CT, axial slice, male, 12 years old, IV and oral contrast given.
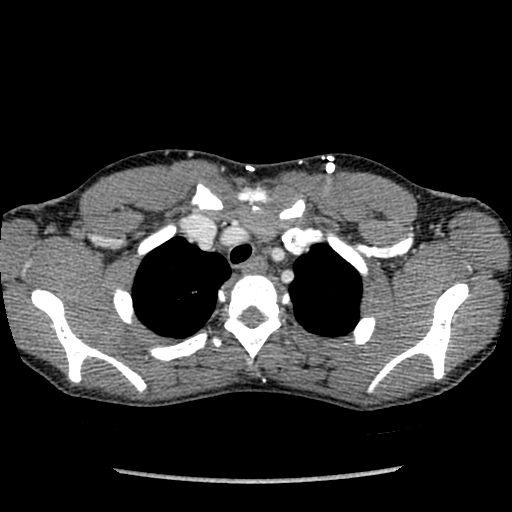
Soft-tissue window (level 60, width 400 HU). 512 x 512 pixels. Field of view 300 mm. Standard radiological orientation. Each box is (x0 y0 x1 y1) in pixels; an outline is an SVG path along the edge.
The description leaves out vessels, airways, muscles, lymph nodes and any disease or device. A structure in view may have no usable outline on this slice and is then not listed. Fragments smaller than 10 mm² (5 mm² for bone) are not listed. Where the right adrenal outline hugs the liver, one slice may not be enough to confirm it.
Structures:
Right lung: outline M174 238H182L202 252L218 254L229 267L228 277L217 288L209 316L188 335L157 332L140 319L134 307L133 291L140 265L153 250Z
Spinal canal: outline M251 306L259 310L262 315L261 322L255 326L246 325L241 318V314L244 309Z
Esophagus: outline M255 256L264 259L267 263V268L265 271L258 274L245 273L243 271V266L247 261Z
Left lung: outline M317 244L327 246L350 265L361 282L357 321L350 330L340 335H322L310 331L294 313V303L290 295V285L296 276L294 265Z
Skeleton: outline M36 290H44L58 298L63 305V315L71 332L88 347L120 362L138 375L145 385L144 388L141 390L138 389L109 361L89 355L81 362L79 380L73 381L69 376L66 352L58 339L51 318L32 301V294Z; outline M117 291L126 292L131 299V314L128 321L123 320L116 310L114 304V296Z; outline M168 226H172L175 229V232L168 239L144 253H141L139 251V246L147 238Z; outline M199 334H203L205 336V341L203 345L188 355H183L172 359H160L153 354V350L156 348L173 346Z; outline M199 185H202L208 189L220 201L221 207L219 209H202L194 203L193 199L196 194L197 187Z; outline M245 276H262L270 281L276 294L278 308L277 319L279 326L266 338L254 355H251L225 327L226 322L230 318L228 308L232 291L235 285Z with a hole M250 305L257 307L268 318L253 329L246 327L236 319Z; (241 192 263 200); (280 200 304 219); outline M330 238L338 239L356 252L365 264L366 271H360L337 252L330 244Z; outline M364 318H371L373 320V330L369 338L364 343H358L356 341L355 329L358 323Z; outline M456 284H464L467 287V296L457 307L451 318L449 341L445 350L443 374L441 377H435L432 360L428 355L416 353L399 361L371 388L370 386L374 379L388 363L415 346L425 337L432 325L436 302L444 292Z
Outer skin contour: outline M160 149L198 150L248 163H272L328 153L353 154L378 162L422 186L467 196L486 204L510 227L511 240L510 298L491 352L463 380L443 393L413 403L370 411L262 392L230 393L173 405L137 407L75 397L59 390L24 361L16 345L1 299V217L18 206L65 194L117 160Z